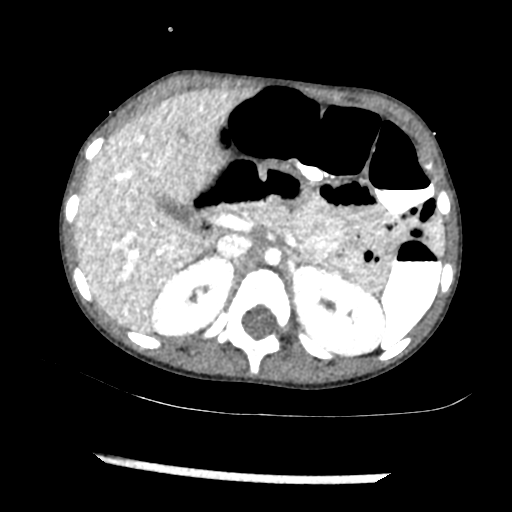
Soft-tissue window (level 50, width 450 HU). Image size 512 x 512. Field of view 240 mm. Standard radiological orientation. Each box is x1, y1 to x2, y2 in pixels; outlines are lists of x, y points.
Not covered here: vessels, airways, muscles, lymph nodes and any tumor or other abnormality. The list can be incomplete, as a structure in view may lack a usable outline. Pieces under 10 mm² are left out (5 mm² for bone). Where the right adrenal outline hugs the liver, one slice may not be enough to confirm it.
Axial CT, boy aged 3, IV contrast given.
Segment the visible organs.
Liver: outline [214, 85, 256, 88, 234, 102, 219, 119, 214, 140, 218, 165, 195, 194, 188, 201, 164, 195, 152, 200, 152, 208, 160, 215, 180, 226, 195, 227, 204, 249, 194, 260, 165, 279, 149, 307, 149, 332, 139, 333, 118, 323, 102, 309, 78, 264, 74, 230, 84, 182, 103, 145, 135, 116, 175, 94]
Right kidney: outline [209, 255, 222, 256, 233, 267, 231, 287, 221, 310, 208, 325, 189, 335, 165, 336, 154, 332, 150, 324, 150, 314, 165, 283, 174, 273]
Gallbladder: outline [157, 198, 167, 198, 188, 206, 194, 212, 193, 219, 185, 225, 159, 212, 153, 206, 153, 202]
Duodenum: outline [235, 157, 248, 158, 259, 164, 261, 183, 269, 200, 264, 203, 228, 207, 204, 213, 196, 212, 190, 205, 191, 201, 217, 170, 226, 161]; x1=198 y1=218 x2=217 y2=241
Large intestine: outline [269, 84, 294, 86, 318, 100, 371, 108, 392, 119, 416, 144, 419, 161, 434, 185, 433, 194, 401, 213, 394, 213, 380, 202, 368, 182, 360, 176, 311, 181, 282, 161, 261, 161, 244, 155, 232, 155, 221, 161, 216, 152, 220, 120, 234, 104]; outline [409, 239, 422, 240, 442, 261, 439, 286, 433, 303, 421, 318, 396, 343, 383, 349, 381, 343, 386, 333, 387, 315, 380, 300, 381, 295, 398, 247, 402, 241]
Pancreas: outline [270, 202, 281, 204, 287, 207, 289, 211, 289, 223, 286, 229, 282, 232, 270, 229, 227, 210, 229, 208, 260, 205]
Spinal canal: x1=242 y1=305 x2=277 y2=341
Stomach: x1=261 y1=162 x2=308 y2=205
Small intestine: outline [348, 178, 363, 179, 377, 200, 396, 215, 435, 196, 446, 235, 444, 258, 423, 238, 401, 239, 378, 299, 330, 271, 303, 263, 296, 240, 289, 230, 290, 208, 306, 199, 311, 182]
Left kidney: outline [302, 266, 317, 268, 341, 278, 376, 300, 385, 315, 385, 329, 375, 348, 358, 355, 341, 355, 324, 349, 307, 335, 298, 319, 293, 300, 293, 275]
Bones: x1=65 y1=194 x2=79 y2=222; x1=73 y1=268 x2=91 y2=300; x1=85 y1=138 x2=103 y2=161; x1=128 y1=332 x2=159 y2=348; outline [259, 269, 273, 272, 282, 281, 288, 297, 290, 313, 283, 326, 278, 323, 271, 310, 262, 303, 256, 304, 242, 315, 242, 327, 250, 337, 257, 341, 273, 334, 279, 344, 276, 351, 266, 353, 262, 357, 258, 370, 254, 373, 251, 371, 248, 356, 243, 349, 235, 346, 228, 339, 221, 343, 216, 335, 205, 337, 204, 334, 221, 311, 228, 311, 238, 288, 248, 274]; x1=299 y1=333 x2=331 y2=359; x1=380 y1=338 x2=410 y2=360; x1=438 y1=191 x2=450 y2=214; x1=440 y1=264 x2=452 y2=292
Skin surface: outline [181, 70, 243, 74, 287, 86, 324, 84, 370, 90, 399, 101, 428, 127, 441, 151, 459, 207, 461, 262, 457, 284, 443, 318, 409, 357, 371, 378, 325, 389, 216, 381, 180, 375, 147, 363, 121, 349, 91, 323, 70, 288, 60, 249, 60, 210, 70, 172, 86, 139, 116, 107, 150, 83]